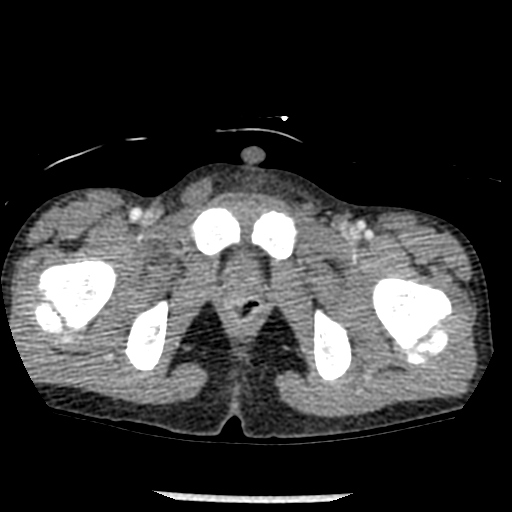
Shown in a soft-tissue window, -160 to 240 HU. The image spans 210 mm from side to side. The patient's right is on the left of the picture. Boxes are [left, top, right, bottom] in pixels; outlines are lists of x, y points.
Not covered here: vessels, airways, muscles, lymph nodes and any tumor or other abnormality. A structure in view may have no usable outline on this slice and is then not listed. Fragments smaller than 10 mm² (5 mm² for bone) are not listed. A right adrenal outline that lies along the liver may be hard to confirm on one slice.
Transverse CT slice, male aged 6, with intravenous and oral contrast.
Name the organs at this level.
Urinary bladder, rectum, right proximal femur and left proximal femur.
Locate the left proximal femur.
Outline 384,279 397,279 425,286 442,292 449,300 451,313 437,324 437,327 447,334 447,340 441,350 432,357 418,363 409,362 405,349 381,320 374,306 373,292 376,285; about 7.6 cm² on this slice.
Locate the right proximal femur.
At [35, 302, 62, 333]; outline 81,262 106,264 113,271 114,280 111,292 103,305 83,326 73,328 64,321 56,306 41,292 39,280 43,271 49,267; about 6.9 cm² on this slice.
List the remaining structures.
- Urinary bladder: [223, 249, 261, 289]; about 2.1 cm² on this slice
- Rectum: [223, 294, 263, 331]; about 1.9 cm² on this slice
- Other bones: [125, 302, 167, 370]; [192, 208, 240, 254]; [251, 211, 295, 259]; [313, 311, 350, 380]
- Outer skin contour: outline 248,153 258,154 271,164 297,174 342,199 418,210 448,222 464,235 473,247 485,277 492,341 485,367 460,405 434,417 368,431 315,438 261,439 235,429 192,436 130,423 83,420 65,415 49,404 21,357 1,306 4,302 1,257 27,218 46,201 71,190 115,187 141,193 157,192 197,168